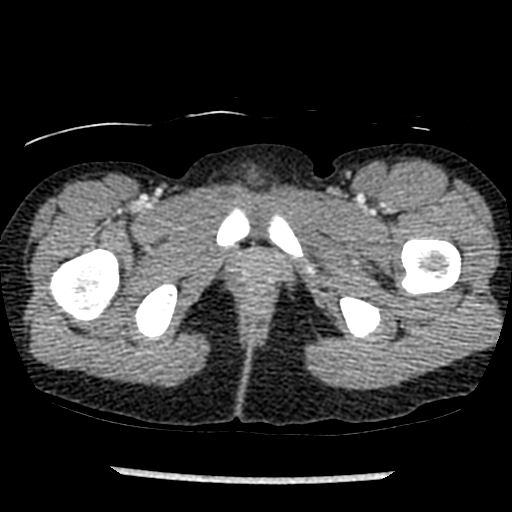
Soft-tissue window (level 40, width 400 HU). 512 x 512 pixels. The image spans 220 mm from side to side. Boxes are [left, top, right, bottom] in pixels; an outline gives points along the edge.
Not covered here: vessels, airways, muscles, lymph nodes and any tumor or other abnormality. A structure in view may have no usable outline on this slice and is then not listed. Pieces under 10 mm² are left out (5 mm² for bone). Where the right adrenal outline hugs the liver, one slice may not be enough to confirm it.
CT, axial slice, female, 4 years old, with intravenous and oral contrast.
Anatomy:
- Right proximal femur: outline 101,248 111,251 116,256 120,268 120,281 107,306 99,315 89,320 79,320 68,314 56,301 51,288 51,277 57,268 72,258; 6.9 cm²
- Left proximal femur: outline 409,240 442,240 449,242 457,250 460,258 460,270 457,279 443,290 420,293 408,291 402,285 406,276 406,269 402,263 401,254 405,243; 5.1 cm²
- Other bones: [135, 284, 176, 338]; [216, 210, 249, 246]; outline 276,217 282,218 288,225 300,245 301,255 296,256 287,252 270,238 269,228; [340, 297, 380, 337]
- Skin surface: outline 400,142 432,144 462,156 492,181 510,209 511,272 507,299 510,303 481,375 464,394 375,423 176,426 139,421 64,401 44,391 32,378 1,304 4,299 0,271 1,226 26,195 51,174 93,161 132,162 161,172 176,173 208,154 256,143 294,148 324,166 352,150